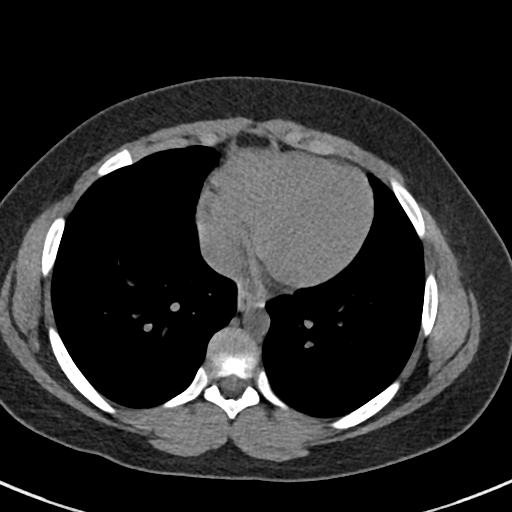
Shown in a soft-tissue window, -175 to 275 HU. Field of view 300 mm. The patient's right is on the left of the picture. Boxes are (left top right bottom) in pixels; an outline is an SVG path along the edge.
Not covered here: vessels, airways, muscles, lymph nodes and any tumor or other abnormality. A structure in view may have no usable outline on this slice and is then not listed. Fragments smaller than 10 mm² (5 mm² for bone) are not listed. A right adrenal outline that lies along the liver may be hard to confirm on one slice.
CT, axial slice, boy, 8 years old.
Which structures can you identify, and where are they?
| Label | Position |
|---|---|
| Spinal canal | outline M228 377L238 378L243 382L244 387L239 395L227 396L221 391L220 382Z |
| Right lung | outline M190 146H205L217 155V162L203 178L193 223L203 261L214 272L228 278L237 289L235 314L209 338L201 364L182 391L156 405L129 407L101 393L68 352L52 308L54 265L66 221L83 194L96 181L151 154Z with a hole M173 301L180 303L176 312L169 310Z with a hole M150 321L154 327L145 332L141 327Z; 114.5 cm² |
| Left lung | outline M370 176L393 193L421 243L423 302L419 328L405 364L384 389L348 413L319 417L289 405L270 384L262 360V347L272 322L266 304L279 296L293 297L297 290L319 286L351 264L362 249L374 221V190Z with a hole M305 317L314 321L309 330L303 327Z; 74.9 cm² |
| Heart | outline M256 150L304 152L351 165L363 172L372 196L368 229L357 251L342 269L313 285L279 291L262 298L241 290L235 279L215 270L205 261L197 221L198 201L209 176L233 156Z; 70.0 cm² |
| Esophagus | (238 292 253 310) |
| Bones | outline M58 219H61L63 221V230L61 233L54 260L45 274L42 271L43 247L50 227Z; outline M51 329L59 337L68 355L81 374L113 411H107L97 406L71 382L59 364L52 348L50 341Z; outline M124 150H126L130 155L131 163L122 165L103 174L99 173V169L105 162Z; outline M200 368L203 370L207 380L200 391L192 399L185 401L183 403L170 407L166 406V403L184 392L191 385Z; outline M213 385L217 388L219 394L225 400H238L243 395L246 389L250 387L256 392L258 401L254 404L248 405L241 409L231 418L220 406L206 399L204 396L205 391Z; outline M227 356L248 357L252 359L251 367L246 368L244 370L247 374L245 377H241L235 373L225 375L218 374L222 368L220 358Z; outline M262 372L265 376L270 392L283 406L274 403L268 399L262 392L258 382L260 374Z; outline M393 384H397V389L394 394L375 413L359 423L348 427L340 428L334 426L336 422L370 401Z; outline M393 182H396L403 188L411 196L419 208L424 223V232L422 235L418 233L396 196L392 185Z; outline M431 275L436 284L438 301L433 325L431 330L427 334L425 333L422 324V314L426 282Z |
| Skin surface | outline M219 76L312 82L358 92L393 107L434 143L510 249V368L478 418L451 441L387 467L334 479L293 482L212 479L149 473L124 467L56 443L29 429L1 408V196L63 137L103 109L157 88Z |